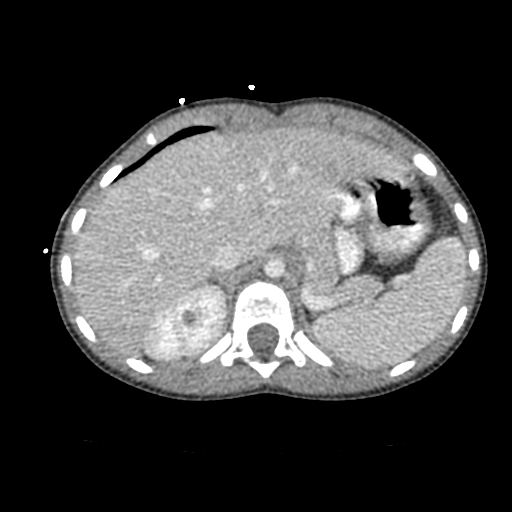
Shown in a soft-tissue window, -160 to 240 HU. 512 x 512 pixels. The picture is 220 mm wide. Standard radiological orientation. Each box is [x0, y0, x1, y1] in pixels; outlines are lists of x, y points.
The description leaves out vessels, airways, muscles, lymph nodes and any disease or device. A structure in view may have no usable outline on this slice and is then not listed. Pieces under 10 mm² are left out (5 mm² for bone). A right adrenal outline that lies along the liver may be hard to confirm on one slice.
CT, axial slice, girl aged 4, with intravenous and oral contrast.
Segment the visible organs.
| Label | Position |
|---|---|
| Liver | outline 290,124 316,126 349,136 402,162 407,168 374,167 354,176 338,193 324,223 169,300 147,324 140,341 140,358 123,353 104,341 84,314 76,290 73,264 84,225 110,186 168,146 187,138 215,131 241,132 |
| Right kidney | outline 209,284 221,289 226,304 223,327 216,340 204,351 189,359 158,360 150,357 144,351 142,343 156,316 178,297 |
| Right lung | [169, 129, 200, 141] |
| Spinal canal | [246, 324, 279, 354] |
| Pancreas | outline 328,230 331,231 330,242 337,272 337,280 334,286 339,287 355,276 369,275 383,286 379,291 366,299 338,303 332,295 316,293 308,288 305,281 302,240 307,234 |
| Spleen | outline 450,236 458,237 465,248 464,286 455,311 425,347 399,363 371,370 338,357 315,338 312,326 318,317 335,308 365,302 399,288 423,252 434,242 |
| Small intestine | [333, 227, 363, 273] |
| Stomach | outline 376,170 390,170 409,176 421,191 432,226 429,236 411,254 389,266 380,265 361,234 340,223 338,218 349,185 360,176 |
| Bones | [61, 255, 71, 285]; [71, 209, 85, 233]; [76, 316, 94, 341]; [100, 165, 121, 186]; [126, 358, 151, 373]; outline 256,282 269,283 281,289 289,304 293,324 290,337 293,343 300,348 294,337 301,331 330,360 330,365 322,365 305,353 305,362 301,366 288,355 276,355 274,351 279,341 278,329 265,321 252,325 247,330 246,338 252,351 247,358 250,362 278,362 267,377 241,356 235,357 230,365 222,363 221,354 207,362 200,360 226,334 233,336 232,326 238,297 245,288; [390, 361, 414, 375]; [414, 154, 436, 175]; [451, 307, 466, 332]; [454, 203, 467, 222]; [469, 249, 478, 270] |
| Skin surface | outline 221,97 266,101 333,97 356,102 404,126 442,161 478,218 485,241 487,271 483,296 467,334 438,368 399,389 360,399 314,400 259,394 200,401 165,397 124,383 99,368 79,348 60,315 50,271 52,243 66,208 95,169 142,126 178,106 |